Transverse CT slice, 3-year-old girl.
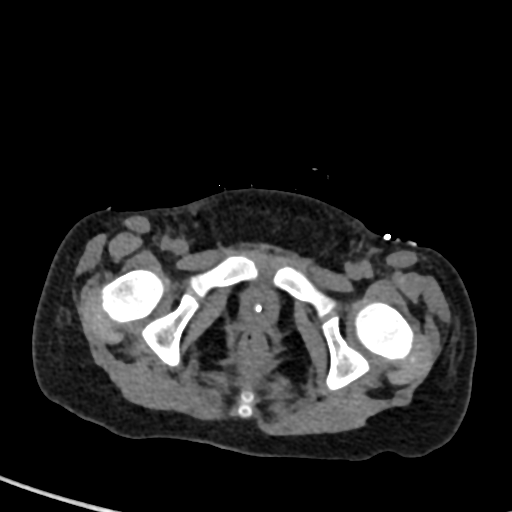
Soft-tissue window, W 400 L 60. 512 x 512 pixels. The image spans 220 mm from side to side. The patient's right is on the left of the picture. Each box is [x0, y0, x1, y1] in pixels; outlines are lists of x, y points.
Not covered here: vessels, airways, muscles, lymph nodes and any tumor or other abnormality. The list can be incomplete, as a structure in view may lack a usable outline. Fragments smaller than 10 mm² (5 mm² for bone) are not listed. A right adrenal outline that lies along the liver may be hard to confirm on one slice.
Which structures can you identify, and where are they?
Right proximal femur at outline 134,269 148,269 155,273 163,283 163,297 156,310 149,316 137,321 120,323 113,320 105,310 100,296 104,289 115,279. Rectum: [237, 329, 269, 382]. Urinary bladder: [239, 283, 280, 324]. Left proximal femur at outline 378,301 394,308 411,328 413,333 412,349 409,355 403,359 391,360 377,355 364,347 356,337 354,320 358,312 366,305. Other bones at outline 186,294 190,295 195,300 197,307 181,331 178,344 179,360 175,365 170,365 162,360 150,347 142,335 142,332 150,323 175,311 183,296; outline 233,256 241,256 250,260 255,267 256,275 248,279 241,279 226,286 212,286 207,289 203,295 199,295 192,287 192,279 209,272 228,258; outline 285,267 291,268 301,274 317,292 333,305 328,312 323,315 320,315 317,307 312,302 298,299 274,282 274,277 276,273 280,269; outline 333,317 337,318 338,331 342,339 350,348 357,352 368,365 368,369 364,373 337,389 331,389 326,382 331,365 331,356 323,325. Skin surface: outline 240,188 282,190 321,200 378,232 433,250 454,268 473,310 476,356 465,414 445,443 413,457 383,455 359,461 256,457 190,441 123,437 71,413 45,394 33,366 34,317 51,262 68,232 80,220 98,211 174,206.